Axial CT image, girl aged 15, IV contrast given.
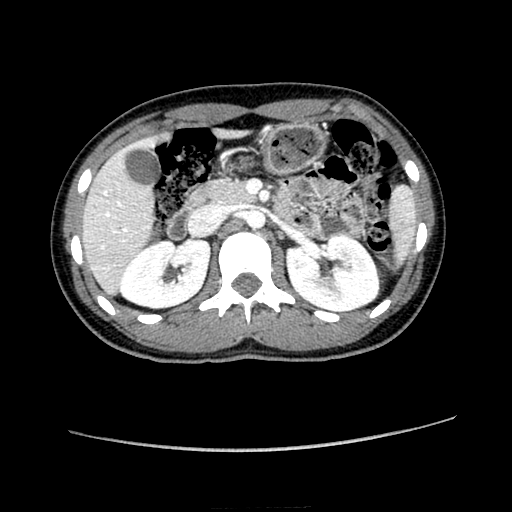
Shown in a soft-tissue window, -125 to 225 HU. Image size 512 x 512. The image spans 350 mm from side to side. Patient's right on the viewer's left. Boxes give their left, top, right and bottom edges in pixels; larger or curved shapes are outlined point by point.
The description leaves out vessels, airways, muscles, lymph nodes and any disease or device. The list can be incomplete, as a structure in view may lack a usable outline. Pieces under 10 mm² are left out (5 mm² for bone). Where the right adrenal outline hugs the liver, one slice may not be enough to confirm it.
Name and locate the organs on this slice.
The vertebral canal is at outline (243, 273) (251, 273) (258, 278) (259, 285) (253, 293) (242, 294) (235, 290) (233, 283) (235, 279). Liver: outline (163, 132) (169, 134) (168, 139) (151, 147) (133, 145) (122, 157) (128, 178) (138, 186) (152, 190) (154, 216) (147, 241) (124, 266) (117, 292) (112, 295) (95, 278) (84, 252) (81, 228) (86, 200) (98, 171) (112, 155) (134, 142); outline (215, 128) (230, 130) (247, 130) (251, 132) (238, 138) (226, 139) (219, 137) (213, 130). The gallbladder is at outline (134, 147) (146, 147) (150, 149) (157, 158) (159, 174) (156, 181) (150, 185) (143, 185) (135, 182) (126, 172) (124, 166) (124, 156) (131, 148). Spleen at outline (401, 184) (408, 186) (413, 194) (415, 224) (409, 251) (400, 266) (396, 268) (394, 262) (395, 250) (389, 222) (388, 207) (395, 188). Stomach: outline (248, 155) (252, 155) (255, 157) (255, 165) (253, 167) (246, 169) (240, 168) (237, 165) (238, 160) (241, 157); outline (288, 124) (307, 124) (319, 129) (325, 137) (324, 150) (314, 162) (303, 169) (283, 175) (271, 173) (263, 165) (264, 142) (275, 128). Pancreas at outline (212, 180) (220, 180) (224, 182) (243, 181) (246, 191) (250, 195) (254, 195) (255, 200) (246, 203) (220, 203) (210, 200) (196, 206) (189, 206) (187, 204) (187, 200) (193, 191) (200, 185). Duodenum: outline (185, 208) (191, 209) (191, 213) (186, 220) (186, 234) (182, 239) (171, 239) (167, 234) (168, 224) (177, 213). Small bowel: outline (333, 154) (341, 156) (360, 178) (379, 173) (352, 188) (362, 201) (364, 226) (360, 237) (338, 234) (327, 239) (312, 238) (288, 225) (274, 209) (278, 180) (308, 171). Large bowel at outline (186, 126) (206, 126) (211, 130) (217, 140) (214, 162) (207, 177) (188, 194) (184, 205) (164, 225) (157, 226) (154, 189) (161, 176) (161, 165) (154, 148) (159, 143) (169, 140) (175, 129); outline (341, 117) (350, 117) (361, 121) (373, 133) (386, 140) (397, 155) (396, 163) (392, 167) (379, 168) (364, 176) (359, 175) (348, 164) (330, 134) (330, 127) (333, 121); outline (384, 175) (388, 176) (391, 180) (391, 191) (386, 212) (390, 233) (390, 245) (385, 251) (376, 253) (369, 247) (366, 241) (366, 234) (370, 224) (365, 216) (364, 186) (375, 178). Right kidney at outline (186, 240) (204, 240) (210, 249) (205, 277) (193, 295) (175, 305) (154, 308) (131, 301) (121, 294) (120, 282) (124, 270) (137, 255) (161, 241) (168, 241) (177, 247). Left kidney: outline (340, 235) (355, 239) (369, 254) (377, 272) (378, 290) (375, 298) (364, 305) (348, 310) (331, 310) (309, 302) (295, 290) (288, 275) (286, 253) (289, 248) (305, 252) (319, 265) (319, 275) (327, 277) (332, 273) (334, 265) (340, 262) (338, 258) (328, 258) (327, 245) (330, 239). Bone at outline (74, 236) (77, 236) (80, 242) (82, 250) (81, 263) (78, 263) (71, 253) (71, 241); outline (87, 169) (90, 171) (91, 174) (89, 185) (82, 192) (79, 192) (77, 188) (79, 179); left=97, top=296, right=115, bottom=315; left=137, top=314, right=161, bottom=324; outline (244, 232) (259, 235) (268, 245) (271, 255) (272, 281) (278, 289) (289, 294) (295, 301) (293, 303) (281, 301) (278, 304) (279, 311) (276, 311) (267, 304) (254, 300) (249, 307) (249, 321) (245, 317) (244, 305) (241, 302) (232, 303) (222, 315) (218, 314) (219, 310) (216, 307) (205, 310) (199, 308) (202, 302) (214, 296) (221, 287) (222, 273) (218, 259) (222, 244) (228, 237) with a hole (242, 272) (252, 272) (262, 282) (259, 289) (247, 299) (231, 286) (233, 279); left=314, top=310, right=339, bottom=322; left=369, top=300, right=390, bottom=318; left=405, top=161, right=419, bottom=181; outline (421, 223) (425, 225) (427, 235) (424, 244) (419, 250) (417, 250) (415, 239) (418, 226). Body surface (skin): outline (264, 82) (309, 82) (356, 90) (385, 107) (417, 141) (435, 172) (445, 211) (443, 255) (425, 302) (413, 320) (387, 343) (338, 359) (163, 363) (112, 347) (97, 337) (74, 312) (62, 292) (52, 264) (52, 213) (70, 165) (101, 129) (143, 102) (202, 86).